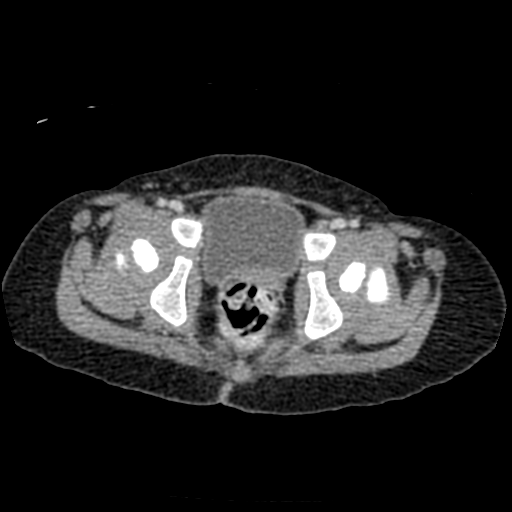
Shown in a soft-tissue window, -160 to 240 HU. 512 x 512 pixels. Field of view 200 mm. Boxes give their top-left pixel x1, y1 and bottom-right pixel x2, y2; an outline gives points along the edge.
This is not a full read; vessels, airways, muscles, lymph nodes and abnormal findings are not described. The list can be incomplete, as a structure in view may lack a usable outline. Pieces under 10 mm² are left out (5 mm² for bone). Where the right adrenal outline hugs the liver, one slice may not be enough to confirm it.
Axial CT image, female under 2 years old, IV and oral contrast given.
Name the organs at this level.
Head of the right femur, bladder, rectum and head of the left femur.
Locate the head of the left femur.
At x1=340 y1=262 x2=364 y2=291; x1=367 y1=267 x2=387 y2=302.
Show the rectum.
Outline [241, 278, 254, 278, 264, 283, 273, 293, 277, 304, 271, 327, 265, 339, 257, 347, 250, 349, 240, 349, 230, 343, 222, 333, 218, 318, 218, 299, 221, 290, 230, 282].
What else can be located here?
Head of the right femur: x1=116 y1=253 x2=123 y2=269; x1=131 y1=239 x2=157 y2=271
Bladder: outline [222, 197, 263, 199, 285, 204, 299, 212, 304, 230, 299, 261, 292, 272, 277, 276, 244, 269, 217, 283, 206, 279, 203, 273, 206, 243, 204, 210, 209, 202]
Remaining bones: outline [178, 256, 191, 260, 191, 266, 185, 279, 184, 287, 186, 318, 179, 325, 174, 325, 161, 316, 151, 306, 150, 298, 153, 290, 171, 273, 175, 259]; x1=171 y1=218 x2=201 y2=247; x1=304 y1=233 x2=335 y2=260; x1=304 y1=271 x2=342 y2=339
Body surface (skin): outline [225, 153, 267, 155, 309, 166, 362, 188, 395, 210, 435, 220, 465, 235, 489, 260, 507, 297, 505, 315, 491, 348, 479, 361, 455, 377, 401, 399, 319, 413, 272, 415, 180, 403, 117, 387, 54, 365, 21, 345, 1, 306, 4, 301, 1, 271, 29, 230, 49, 209, 80, 192, 103, 188, 195, 158]